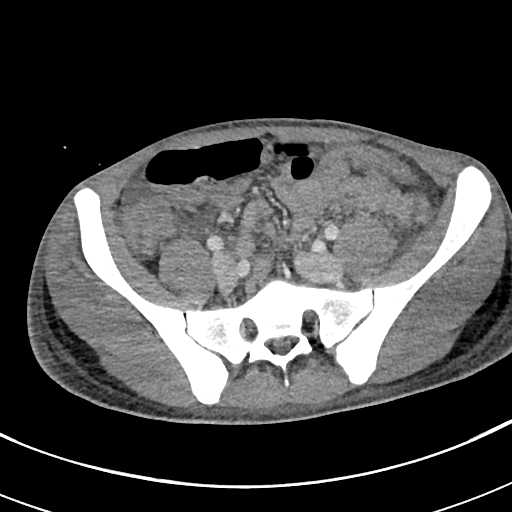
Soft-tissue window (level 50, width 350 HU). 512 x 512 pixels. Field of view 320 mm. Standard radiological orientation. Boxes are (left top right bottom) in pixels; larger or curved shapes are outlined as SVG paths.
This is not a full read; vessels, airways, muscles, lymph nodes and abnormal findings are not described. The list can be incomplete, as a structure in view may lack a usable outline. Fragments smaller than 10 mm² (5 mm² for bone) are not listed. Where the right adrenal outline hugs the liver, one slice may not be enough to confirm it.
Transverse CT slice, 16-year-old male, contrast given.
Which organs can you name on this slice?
Small intestine and large intestine.
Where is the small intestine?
Outline M338 147L343 148L353 175L362 176L368 170L376 169L395 183L403 194L412 193L411 225L406 227L393 215L379 209L354 208L338 214L323 211L315 217L316 229L305 240L277 252L268 275L262 280L257 279L251 258L240 257L234 252L247 203L262 195L273 209L270 221L275 231L286 234L291 226L290 211L272 187V179L280 172L279 165L295 157L319 161L327 151Z.
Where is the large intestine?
Outline M247 136H259L273 142L302 141L319 146L323 153L319 158L295 155L263 165L236 205L223 208L208 203L198 204L199 215L190 227L161 239L151 259L136 257L122 234L121 219L134 200L153 193L142 179L148 159L161 149L192 147Z; outline M353 143L367 144L397 156L413 169L419 177L418 183L415 185L401 183L377 167L363 169L352 168L348 162L345 147Z; (414 192 432 225).
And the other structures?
- Skeleton: outline M470 166L479 170L487 180L489 204L464 243L402 308L381 343L375 368L363 383L350 381L336 358L337 346L347 337L327 347L320 337L319 316L309 308L301 315L299 329L311 350L294 356L284 369L267 359L250 361L248 351L238 363H233L218 351L209 349L221 360L227 372L219 398L211 404L201 402L193 393L187 374L154 325L91 268L82 249L80 221L74 200V196L84 188L98 196L104 235L120 275L139 296L155 305L179 310L185 319L188 310L237 308L274 281L350 293L370 288L373 295L377 287L408 280L423 269L439 249L451 219L458 177Z with a hole M243 317L251 318L258 327V336L252 343L240 335L239 325Z with a hole M288 334L296 335L300 340L284 356L274 355L263 344L270 337Z
- Outer skin contour: outline M276 117L337 120L388 132L471 156L493 175L511 208L510 355L460 381L393 401L310 419L258 425L175 423L137 417L95 405L59 385L34 355L27 330L26 307L38 246L67 194L96 172L184 130L229 120Z